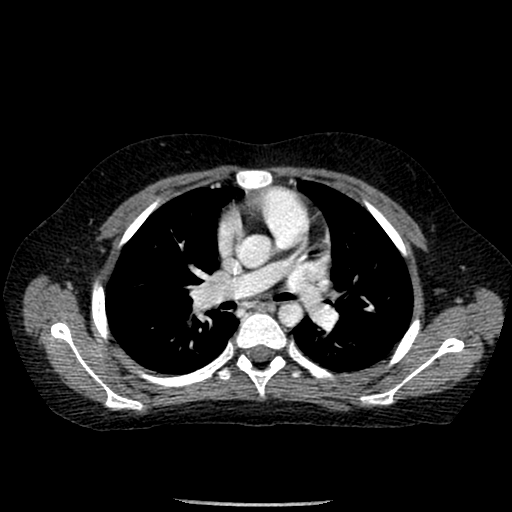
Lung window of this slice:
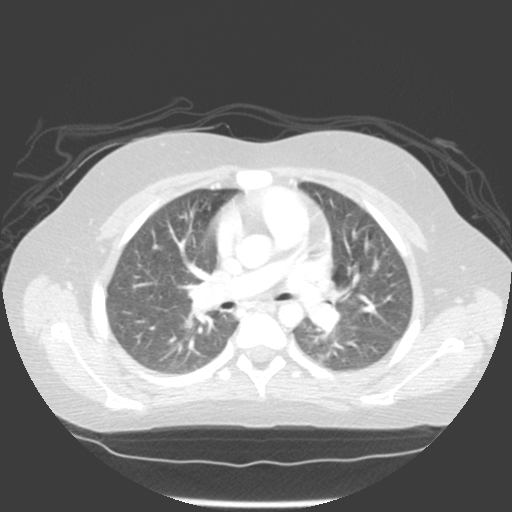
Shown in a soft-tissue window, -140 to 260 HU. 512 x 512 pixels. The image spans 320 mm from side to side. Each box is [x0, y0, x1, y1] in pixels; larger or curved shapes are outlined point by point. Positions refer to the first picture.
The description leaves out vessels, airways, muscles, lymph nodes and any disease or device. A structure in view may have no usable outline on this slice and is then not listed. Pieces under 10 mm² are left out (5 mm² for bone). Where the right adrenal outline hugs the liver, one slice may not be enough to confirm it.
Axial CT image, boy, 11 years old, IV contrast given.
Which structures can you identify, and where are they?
- Right lung: outline 199,188 235,188 237,192 219,208 209,224 217,248 215,268 211,272 205,271 193,261 184,260 187,271 198,281 179,286 191,300 183,326 189,330 198,324 196,332 208,334 214,327 214,320 209,315 213,310 230,314 237,324 223,348 206,363 179,373 160,371 140,363 118,342 108,320 106,289 124,247 142,225 165,204 with a hole 168,224 179,241 184,237 187,239 184,257 169,232 with a hole 190,337 194,338 194,347 200,353 198,356 192,352 186,354 with a hole 178,341 182,344 182,351 178,353 175,350 164,358
- Vertebral canal: [250, 346, 270, 361]
- Esophagus: [255, 302, 275, 313]
- Left lung: outline 301,182 326,186 362,208 391,241 407,270 411,286 411,314 407,326 384,355 365,367 327,367 324,361 336,353 333,349 314,357 300,347 294,336 293,330 308,319 316,332 311,336 315,344 329,339 333,348 342,350 344,347 336,336 341,316 336,304 350,295 349,287 339,289 332,280 334,263 330,226 320,206 299,187 with a hole 356,272 360,280 352,287 351,280 with a hole 360,293 376,306 375,314 361,309 364,303 358,297
- Bone: outline 57,323 63,323 67,326 70,331 71,340 78,354 101,382 116,395 138,402 141,405 140,408 128,406 111,407 106,404 108,394 102,384 86,370 78,360 72,347 65,340 61,338 56,338 52,335 51,327; [92, 288, 106, 337]; outline 154,203 156,203 156,206 133,234 127,240 121,243 124,233 130,225 147,208; outline 229,344 231,344 232,347 232,353 230,357 215,369 208,377 200,381 179,386 167,386 152,381 145,377 145,375 147,375 157,378 173,378 190,374 207,366 218,358 224,352; [218, 368, 229, 379]; [237, 313, 285, 348]; outline 242,355 245,356 250,362 250,368 256,372 265,372 268,370 270,368 271,362 277,356 279,356 284,361 283,366 267,380 263,387 262,394 260,393 250,376 238,365 238,360; [238, 171, 271, 188]; outline 291,344 304,358 325,371 326,373 321,376 314,375 308,368 298,362 290,354; outline 448,338 455,338 460,340 463,343 463,347 461,350 458,352 446,352 434,358 428,365 412,376 393,393 391,402 382,405 375,405 366,399 361,399 365,396 384,394 393,389 397,384 401,383 421,365 429,360; outline 367,204 376,209 396,231 405,246 404,251 402,251 394,243 368,209; outline 416,321 419,325 419,328 411,346 398,361 393,363 392,359 398,346 411,325
- Body surface (skin): outline 178,132 210,134 252,143 275,142 317,132 349,132 382,140 416,160 433,178 455,211 510,259 510,297 497,339 477,383 448,421 405,427 253,427 198,423 102,431 73,423 50,407 22,359 2,298 2,286 12,258 24,238 104,158 132,142